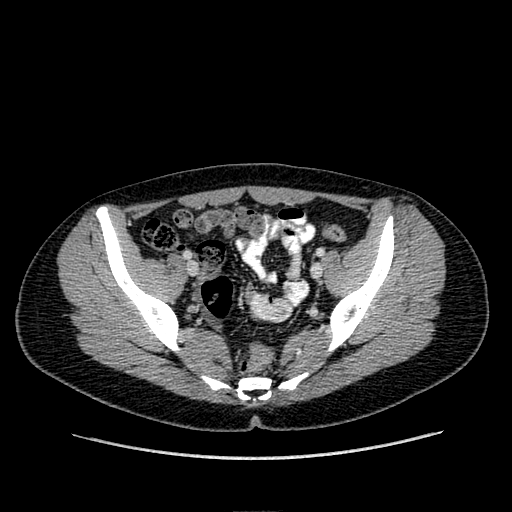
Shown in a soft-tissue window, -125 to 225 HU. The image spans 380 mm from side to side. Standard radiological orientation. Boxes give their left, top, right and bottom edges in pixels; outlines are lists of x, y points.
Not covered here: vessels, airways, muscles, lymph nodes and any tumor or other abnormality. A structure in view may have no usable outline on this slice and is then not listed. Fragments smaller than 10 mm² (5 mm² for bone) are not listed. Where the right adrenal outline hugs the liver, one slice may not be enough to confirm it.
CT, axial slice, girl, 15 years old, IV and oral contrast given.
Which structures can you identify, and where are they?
Small intestine: outline (235, 205) (272, 216) (283, 207) (298, 207) (306, 212) (306, 220) (315, 227) (314, 236) (302, 246) (300, 273) (309, 290) (284, 321) (255, 319) (246, 305) (249, 282) (268, 296) (277, 298) (281, 294) (291, 258) (279, 240) (271, 240) (262, 253) (263, 265) (277, 273) (277, 282) (270, 284) (264, 282) (238, 252) (235, 240) (250, 237) (242, 228) (237, 227) (232, 235) (227, 236) (220, 225) (215, 225) (205, 234) (196, 234) (180, 228) (173, 218) (178, 209) (184, 209) (195, 217) (213, 209) (229, 211). The large intestine is at outline (149, 217) (156, 217) (172, 225) (179, 240) (185, 246) (185, 249) (177, 254) (166, 254) (154, 250) (145, 244) (140, 237) (140, 230) (142, 224); outline (210, 238) (217, 238) (225, 242) (226, 256) (220, 269) (231, 278) (234, 288) (231, 312) (227, 320) (222, 324) (210, 321) (203, 314) (197, 302) (198, 282) (203, 274) (203, 269) (196, 258) (194, 247) (198, 242); outline (252, 341) (264, 342) (271, 348) (273, 352) (273, 360) (271, 367) (265, 373) (242, 374) (236, 365) (235, 356) (238, 350) (244, 344); outline (327, 223) (335, 223) (340, 226) (345, 233) (345, 238) (342, 241) (338, 242) (332, 242) (326, 239) (322, 235) (321, 231) (323, 226). Bones: outline (101, 207) (107, 209) (118, 239) (125, 268) (132, 281) (144, 293) (165, 303) (174, 313) (178, 324) (175, 341) (176, 349) (168, 347) (149, 330) (149, 326) (137, 307) (115, 280) (109, 266) (101, 224) (96, 215) (96, 212); outline (202, 376) (217, 380) (226, 384) (229, 387) (221, 387) (214, 390) (203, 379); outline (248, 377) (267, 378) (271, 380) (271, 383) (268, 388) (243, 389) (242, 392) (249, 397) (248, 399) (243, 400) (237, 394) (237, 389) (239, 386) (238, 383) (241, 379); left=259, top=391, right=271, bottom=400; outline (306, 372) (307, 375) (302, 378) (293, 389) (279, 387) (283, 382) (286, 382); outline (390, 216) (392, 218) (394, 248) (388, 273) (354, 330) (331, 350) (329, 348) (333, 335) (330, 325) (332, 312) (342, 299) (360, 288) (369, 277) (375, 264) (385, 222). Skin surface at outline (250, 162) (319, 168) (374, 180) (412, 192) (443, 213) (468, 240) (485, 275) (489, 318) (483, 340) (472, 358) (443, 382) (385, 411) (341, 425) (300, 431) (198, 431) (165, 425) (124, 413) (87, 397) (45, 374) (28, 360) (20, 347) (15, 327) (20, 286) (34, 255) (65, 218) (92, 198) (129, 184) (183, 170).